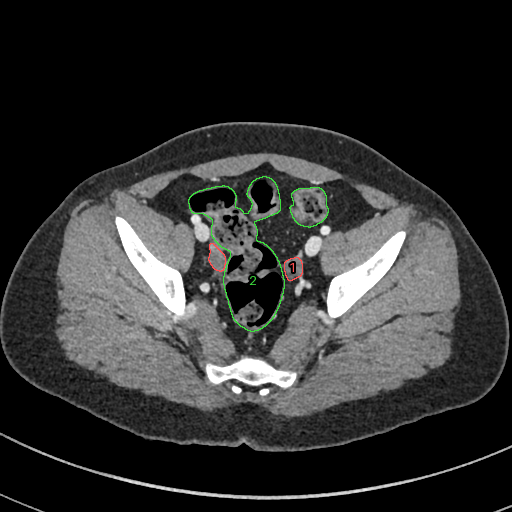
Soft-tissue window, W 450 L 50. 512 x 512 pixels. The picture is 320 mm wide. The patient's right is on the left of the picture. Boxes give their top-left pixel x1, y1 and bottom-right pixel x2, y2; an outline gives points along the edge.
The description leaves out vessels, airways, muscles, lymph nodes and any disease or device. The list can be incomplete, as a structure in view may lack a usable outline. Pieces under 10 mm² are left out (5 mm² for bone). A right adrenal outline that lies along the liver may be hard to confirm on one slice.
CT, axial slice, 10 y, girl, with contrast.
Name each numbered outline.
1: gonads (ovaries)
2: large intestine
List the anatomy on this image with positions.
The large intestine is at outline [262, 176, 275, 182, 280, 210, 254, 222, 256, 239, 266, 244, 277, 257, 284, 288, 272, 319, 262, 328, 250, 331, 233, 319, 226, 297, 223, 276, 230, 252, 212, 237, 212, 220, 202, 213, 191, 212, 188, 199, 199, 190, 224, 185, 234, 191, 235, 206, 247, 213, 252, 204, 246, 194, 248, 187]; x1=289 y1=187 x2=328 y2=227. Gonads (ovaries): x1=208 y1=243 x2=225 y2=271; x1=284 y1=257 x2=302 y2=280. Skeleton: outline [116, 217, 124, 219, 130, 225, 151, 254, 162, 263, 179, 272, 185, 298, 185, 308, 182, 315, 174, 319, 175, 314, 172, 311, 168, 312, 169, 310, 130, 261, 116, 226]; outline [245, 358, 260, 360, 275, 370, 294, 373, 295, 379, 287, 387, 282, 387, 270, 381, 256, 385, 247, 383, 235, 377, 230, 377, 219, 383, 214, 383, 209, 379, 206, 371, 206, 366, 208, 364, 225, 367]; x1=232 y1=386 x2=241 y2=393; outline [399, 231, 403, 231, 405, 237, 389, 269, 341, 315, 331, 317, 327, 308, 327, 295, 331, 281, 336, 276, 368, 260]. The outer skin contour is at outline [225, 122, 278, 122, 339, 132, 369, 146, 445, 201, 486, 258, 510, 314, 510, 355, 498, 379, 483, 396, 463, 407, 362, 441, 300, 453, 267, 454, 244, 446, 173, 445, 144, 439, 39, 389, 11, 365, 1, 353, 1, 293, 25, 246, 45, 220, 79, 184, 94, 174, 130, 160, 184, 132].